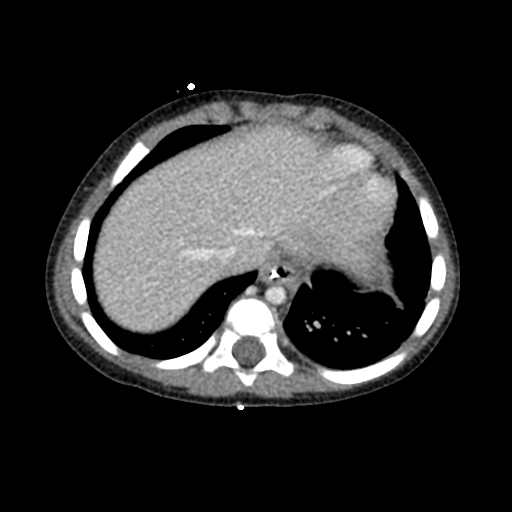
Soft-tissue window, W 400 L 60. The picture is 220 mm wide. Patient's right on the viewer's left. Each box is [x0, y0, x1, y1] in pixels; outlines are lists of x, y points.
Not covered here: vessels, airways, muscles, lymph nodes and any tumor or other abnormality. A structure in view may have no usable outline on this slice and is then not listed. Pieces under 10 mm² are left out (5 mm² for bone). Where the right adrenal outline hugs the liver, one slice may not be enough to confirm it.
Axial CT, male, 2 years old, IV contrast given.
Structures:
| Structure | Location |
|---|---|
| Right lung | outline 88,267 95,303 101,314 116,330 138,338 152,338 172,331 191,314 206,293 217,284 247,274 253,274 254,277 228,301 216,327 194,349 174,357 152,357 141,343 133,351 125,349 98,322 86,281; outline 105,210 106,211 99,222 97,233 93,241 93,248 90,253 90,260 88,261 89,238 91,230 95,221; outline 189,126 222,127 224,130 200,139 181,149 178,149 138,173 134,177 130,177 131,172 167,136 177,130 |
| Liver | outline 259,123 293,126 324,142 327,145 318,164 321,183 349,212 382,233 379,243 364,254 336,265 296,259 272,250 255,267 216,280 180,319 164,329 139,332 117,324 99,302 93,275 98,236 114,203 132,182 169,158 233,128 |
| Vertebral canal | outline 243,335 256,336 260,338 263,342 263,355 261,359 253,365 244,365 240,363 233,355 233,344 237,338 |
| Esophagus | outline 273,259 284,260 293,264 296,267 299,274 297,279 292,283 284,285 267,284 260,280 258,276 261,266 |
| Left lung | outline 400,181 407,187 419,213 431,261 421,312 407,336 404,339 394,337 396,347 378,359 354,367 322,363 304,352 284,326 299,290 306,287 312,294 316,293 314,278 317,276 335,276 348,286 349,292 374,298 385,296 395,310 402,312 406,308 397,289 400,277 395,255 387,241 398,213 with a hole 306,317 309,320 319,319 322,328 309,334 303,327 |
| Heart | outline 344,140 367,146 381,161 394,184 393,208 387,224 382,229 374,228 346,207 322,181 322,155 331,145 |
| Spleen | outline 378,247 382,247 384,249 388,267 388,277 383,283 373,286 364,285 353,279 345,272 343,269 343,266 345,264 364,256 |
| Bone | [71, 268, 86, 303]; [74, 219, 89, 260]; outline 85,312 95,321 115,346 116,353 114,354 103,348 89,332 82,318 82,314; outline 139,142 148,151 118,182 112,184 114,175 119,166 134,146; outline 212,336 215,342 200,361 183,368 177,369 166,369 161,368 157,365 160,362 174,359 196,350; outline 251,298 262,302 270,311 273,326 269,332 276,335 277,347 292,365 292,371 288,375 272,369 256,371 251,384 246,385 236,372 246,375 253,374 254,368 266,356 266,349 258,336 240,335 233,343 231,355 238,365 236,368 220,365 212,371 207,371 204,369 204,362 218,348 224,332 227,329 234,330 227,320 231,308 240,300; outline 400,354 404,355 402,359 391,369 380,375 364,381 351,384 344,384 332,381 323,375 324,371 351,371 366,368; [416, 299, 439, 335]; [420, 199, 437, 237]; [431, 255, 445, 290] |
| Body surface (skin) | outline 213,89 315,93 340,98 380,117 416,152 439,193 451,223 459,262 459,291 453,315 441,338 407,375 375,391 329,403 289,407 203,405 169,399 115,381 89,365 63,338 48,306 45,270 52,238 76,188 103,151 137,120 184,94 |